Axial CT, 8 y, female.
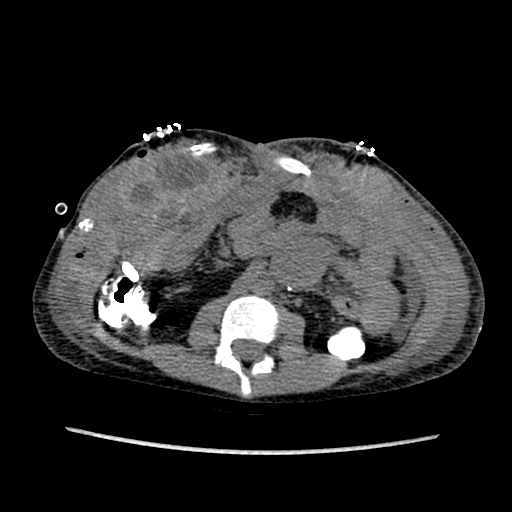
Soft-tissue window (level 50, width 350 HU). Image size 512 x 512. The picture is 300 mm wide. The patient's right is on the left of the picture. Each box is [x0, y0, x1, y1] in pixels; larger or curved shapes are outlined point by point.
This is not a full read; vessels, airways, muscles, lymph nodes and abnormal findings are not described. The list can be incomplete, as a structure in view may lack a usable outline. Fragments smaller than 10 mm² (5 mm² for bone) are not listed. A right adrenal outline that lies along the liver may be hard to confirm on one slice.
Structures:
Small bowel: outline 254,185 270,185 276,189 271,208 279,217 313,222 316,219 316,195 331,193 357,206 387,232 395,250 390,278 401,293 401,306 393,327 386,334 370,333 332,308 321,293 288,289 271,272 268,258 239,259 223,223 209,235 182,270 138,268 137,256 152,241 231,192; area 63.1 cm²
Large bowel: outline 117,273 123,273 132,282 138,283 147,289 157,315 153,325 139,327 128,321 121,327 112,328 99,317 97,304 102,285 110,276; outline 346,326 356,326 361,330 364,339 365,350 360,357 353,357 345,360 332,354 327,348 329,336 336,330; area 12.1 cm²
Bone: outline 252,296 269,302 275,310 277,321 272,332 273,336 269,341 264,342 253,337 237,337 229,345 231,355 239,363 241,373 247,378 249,383 249,392 244,393 241,376 231,368 223,366 220,361 217,363 216,355 221,343 222,324 226,310 233,301; [252, 357, 273, 374]
Body surface (skin): outline 183,128 205,128 259,143 300,136 345,140 354,142 358,149 367,150 391,167 439,211 461,237 477,265 483,284 485,310 477,340 467,358 454,371 406,389 301,405 258,405 174,391 95,375 59,359 42,340 32,313 34,287 54,239 71,220 84,191 123,152 141,140 148,141